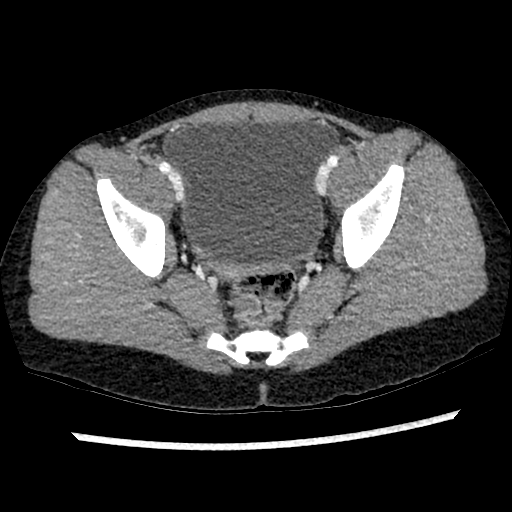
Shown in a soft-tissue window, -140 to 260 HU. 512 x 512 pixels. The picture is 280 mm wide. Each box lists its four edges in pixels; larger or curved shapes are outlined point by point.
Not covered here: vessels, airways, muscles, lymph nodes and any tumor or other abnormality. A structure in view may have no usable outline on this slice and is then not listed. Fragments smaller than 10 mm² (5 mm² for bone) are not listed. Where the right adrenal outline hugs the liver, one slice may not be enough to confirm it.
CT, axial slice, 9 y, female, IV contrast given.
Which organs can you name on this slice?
Large intestine, urinary bladder and rectum.
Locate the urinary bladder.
Outline (245, 119) (257, 122) (322, 120) (339, 133) (338, 146) (317, 169) (315, 185) (322, 205) (323, 226) (313, 253) (301, 264) (214, 264) (202, 259) (186, 238) (181, 219) (184, 183) (179, 172) (161, 153) (162, 138) (171, 128) (181, 124) (233, 124).
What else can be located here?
- Large intestine: left=232, top=270, right=296, bottom=304
- Rectum: left=232, top=298, right=284, bottom=328
- Skeleton: outline (102, 178) (108, 178) (125, 199) (142, 210) (158, 216) (164, 223) (164, 263) (156, 276) (146, 275) (137, 268) (116, 243) (97, 193) (97, 181); outline (255, 330) (266, 330) (282, 340) (296, 332) (301, 332) (306, 337) (308, 346) (293, 351) (275, 365) (266, 363) (271, 353) (270, 351) (246, 351) (245, 356) (249, 361) (245, 364) (241, 364) (226, 353) (207, 346) (208, 339) (212, 333) (219, 334) (228, 342) (231, 342) (240, 335); outline (392, 164) (401, 166) (404, 174) (396, 217) (378, 249) (362, 265) (353, 268) (348, 265) (343, 254) (341, 222) (344, 212) (367, 194)
- Outer skin contour: outline (252, 88) (300, 92) (368, 114) (406, 122) (432, 136) (465, 164) (510, 228) (510, 292) (495, 335) (452, 363) (386, 388) (308, 407) (261, 407) (229, 413) (145, 403) (29, 366) (18, 349) (1, 298) (0, 257) (1, 248) (22, 208) (41, 180) (70, 149) (91, 136) (193, 96)